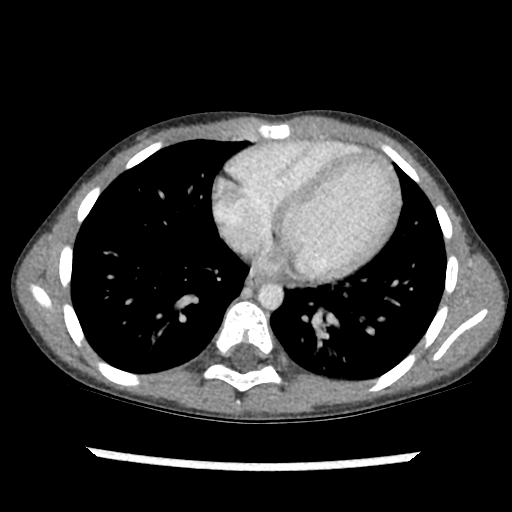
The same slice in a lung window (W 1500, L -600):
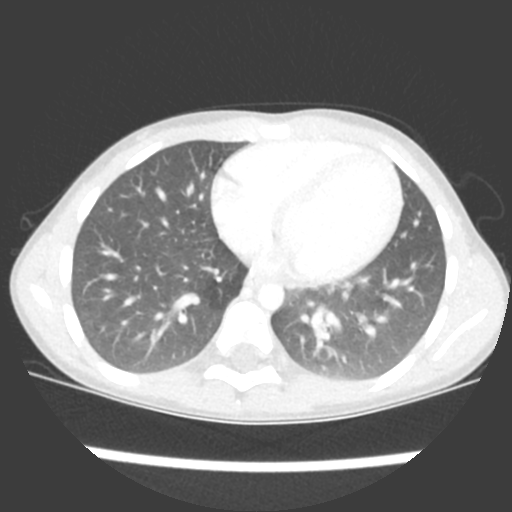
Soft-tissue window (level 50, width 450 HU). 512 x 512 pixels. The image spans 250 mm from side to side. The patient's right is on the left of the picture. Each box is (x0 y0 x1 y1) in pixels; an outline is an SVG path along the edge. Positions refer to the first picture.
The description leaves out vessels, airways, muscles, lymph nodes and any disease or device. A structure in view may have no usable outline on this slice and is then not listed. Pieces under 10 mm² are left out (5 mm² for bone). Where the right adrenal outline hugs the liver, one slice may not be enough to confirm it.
Transverse CT slice, female, 4 years old, with intravenous contrast.
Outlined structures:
Right lung: outline M190 140L244 143L223 162L213 177L209 198L211 216L219 237L247 267V273L239 294L225 308L217 330L196 355L158 371H128L101 357L80 324L72 301L74 245L96 201L121 174L159 150Z with a hole M184 293H195L200 301L183 310L188 319L184 324L173 317L152 345L151 332L164 321L156 320L155 315L159 311L164 314L170 311L173 303Z; 66.9 cm². Right nipple region: (133 129 152 142). Heart at outline M278 139H327L356 143L381 153L393 166L401 193L395 225L381 248L350 273L314 285H286L242 258L221 236L212 211V187L218 172L239 152L255 144Z; 53.0 cm². Spinal canal: (229 342 258 371). Esophagus: (245 271 266 289). Left lung: outline M398 169L425 195L441 230L445 279L435 313L405 356L379 375L358 379L307 369L289 356L272 329L270 317L283 303L286 291L323 286L333 289L341 284L348 286V278L380 252L396 229L404 203Z with a hole M321 305L337 317L340 327L333 328L330 338L318 348L313 329L300 317L303 314L310 317Z; 40.8 cm². Bones: (32 285 51 307); (59 247 71 285); outline M66 304L72 308L81 328L83 336L80 340L79 345L73 340L65 324L63 308Z; (77 188 99 221); outline M99 363L107 364L118 370L134 375L137 378L138 383L135 385H123L111 381L100 371L98 365Z; (126 142 160 167); outline M213 365H221L240 374H244L250 371H257L267 366H271L280 380L279 382L257 383L246 390H240L223 379L217 377H206L204 374Z; (217 302 271 353); (259 124 289 138); outline M410 355L414 357V360L410 368L404 374L391 384L379 390H370L384 374Z; outline M383 146H389L403 158L414 169L417 174L418 180H415L406 173L384 151L382 148Z; outline M443 307L447 308V314L444 323L434 340L428 346H426L425 336L428 328L437 313Z; outline M483 309L487 311L484 317L476 324L464 330L450 344L445 352L438 359L435 360L433 358L434 354L447 338L459 326Z; (436 206 452 238); (446 256 458 292). The skin surface is at outline M306 110L347 112L393 128L422 150L449 184L510 286L509 301L495 342L476 367L430 395L368 413L319 421L233 423L177 415L109 397L70 377L45 355L16 310L12 275L30 238L98 158L128 136L180 116L217 111L276 114Z.